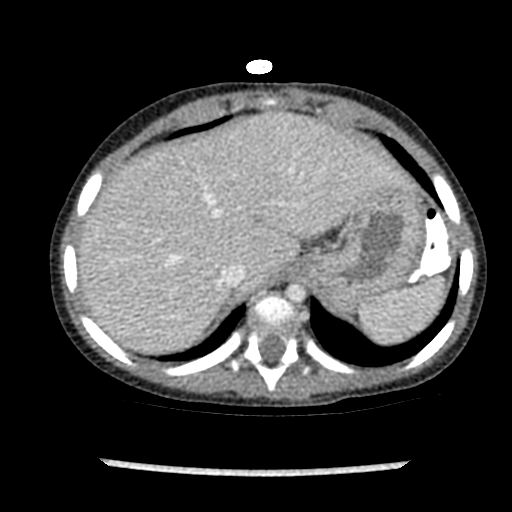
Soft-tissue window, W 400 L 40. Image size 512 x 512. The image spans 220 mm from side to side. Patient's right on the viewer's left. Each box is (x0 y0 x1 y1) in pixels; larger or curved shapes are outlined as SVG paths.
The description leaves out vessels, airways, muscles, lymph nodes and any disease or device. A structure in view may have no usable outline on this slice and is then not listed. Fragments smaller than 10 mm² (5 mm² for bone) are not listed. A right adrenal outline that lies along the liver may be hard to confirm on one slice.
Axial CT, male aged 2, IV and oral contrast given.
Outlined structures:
Spinal canal: outline M268 331L279 332L282 335L285 342L283 354L273 362L265 361L262 358L259 351V340L261 336Z
Right lung: outline M239 308L242 309V312L230 331L218 343H213L210 340L212 336L232 313Z
Left lung: outline M451 294L453 299L449 315L439 330L415 352L384 363L361 365L336 356L323 345L312 326V305L315 301L327 314L351 327L380 352L403 346L424 333L441 316Z; outline M387 140L397 145L422 171L431 185V192L395 155L393 151L385 143Z
Liver: outline M270 112L296 114L360 134L390 159L418 191L392 184L370 188L333 225L301 237L297 249L287 260L234 286L216 306L198 335L184 347L142 351L113 338L94 317L81 278L84 234L113 176L122 166L142 154Z
Spleen: outline M435 277L445 279L442 298L434 315L419 330L402 340L389 343L374 339L366 331L359 314V306L364 300L410 288Z
Stomach: outline M384 187L408 192L423 207L425 234L421 253L401 287L367 295L352 312L344 313L331 304L313 281L294 274L292 269L302 256L317 251H336L341 245L340 233L349 216L366 197Z
Large intestine: outline M433 205L437 207L447 229L450 246V264L445 271L436 273L426 279L410 283L424 253L428 236L427 208Z
Bones: (64 246 76 291); (77 174 101 215); outline M84 317L90 319L123 352L130 362L129 364L114 357L90 335L83 324L82 318Z; outline M235 333L239 335V343L221 361L205 369L183 375H172L167 372V370L171 368L182 366L212 353L225 344Z; outline M253 334H255L258 339L257 349L260 355V359L257 363L271 370L278 368L284 364L282 361V357L286 351L287 343L291 339L295 341V350L297 358L286 366L275 382L273 389H269L264 377L260 373L256 365L244 355L249 346V338Z; outline M269 297H276L278 299L284 300L290 307L291 313L285 315L283 318L269 321L256 309L257 304Z; (303 368 308 374); outline M310 341L321 352L347 367L351 371H335L324 366L308 352L307 346Z; outline M450 322L453 323V327L443 344L432 355L421 363L412 367H407L414 358Z; outline M436 176L441 177L451 190L459 212L458 222L451 219L446 212L434 183V178Z; (460 249 473 293)
Skin surface: outline M255 73L290 82L348 86L389 102L423 131L457 178L481 230L486 256L485 290L477 320L465 345L431 379L409 389L319 407L245 408L187 403L145 393L111 377L91 363L65 332L52 298L50 242L64 200L89 157L116 127L147 105L181 90L238 80Z